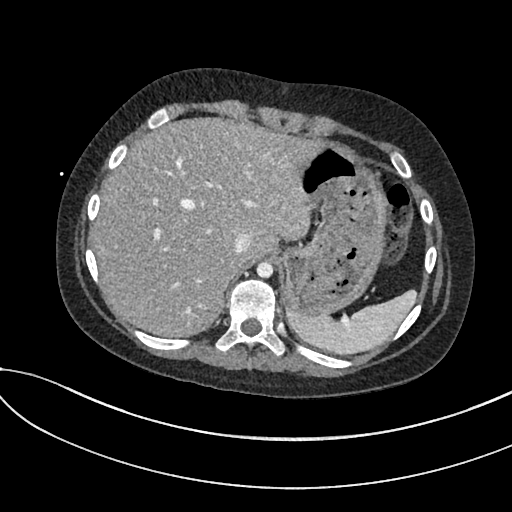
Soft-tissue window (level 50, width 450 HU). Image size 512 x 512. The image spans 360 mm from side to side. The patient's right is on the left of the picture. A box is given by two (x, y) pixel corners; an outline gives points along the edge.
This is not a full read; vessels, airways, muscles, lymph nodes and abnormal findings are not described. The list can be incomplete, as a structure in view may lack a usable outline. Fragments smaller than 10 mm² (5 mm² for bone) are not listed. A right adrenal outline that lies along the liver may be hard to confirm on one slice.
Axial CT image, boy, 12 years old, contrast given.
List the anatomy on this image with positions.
| Structure | Location |
|---|---|
| Spinal canal | (241, 319)-(261, 336) |
| Liver | outline (194, 118) (238, 120) (277, 134) (332, 143) (318, 151) (299, 175) (298, 185) (309, 209) (309, 225) (305, 234) (295, 240) (282, 235) (274, 251) (247, 260) (227, 284) (223, 308) (206, 330) (186, 337) (167, 337) (135, 326) (104, 295) (97, 259) (90, 247) (90, 226) (100, 212) (104, 180) (123, 162) (132, 143) (160, 126); 171.5 cm² |
| Spleen | outline (411, 289) (416, 291) (415, 300) (394, 334) (383, 344) (356, 353) (338, 354) (311, 345) (295, 332) (285, 311) (287, 306) (301, 314) (328, 314) (335, 320) (346, 321) (362, 308) (386, 302); 21.4 cm² |
| Stomach | outline (334, 145) (353, 152) (379, 186) (385, 207) (381, 251) (373, 277) (357, 298) (328, 313) (302, 313) (286, 303) (286, 270) (281, 256) (287, 250) (309, 244) (318, 230) (322, 213) (310, 204) (302, 191) (300, 176) (318, 153); 59.1 cm² |
| Large intestine | (381, 180)-(413, 267); 10.2 cm² |
| Bones | (86, 250)-(97, 280); (88, 195)-(100, 219); (109, 146)-(126, 168); outline (137, 331) (155, 338) (185, 340) (187, 341) (187, 343) (182, 347) (176, 349) (158, 349) (145, 344) (136, 335) (135, 333); (149, 110)-(168, 127); outline (249, 280) (264, 283) (273, 292) (274, 303) (271, 329) (282, 344) (283, 351) (279, 355) (260, 341) (236, 342) (224, 351) (216, 346) (231, 325) (230, 300) (232, 292) (240, 283) with a hole (248, 316) (255, 316) (262, 325) (262, 330) (253, 337) (245, 335) (239, 328) (241, 322); (278, 323)-(282, 330); outline (300, 346) (323, 354) (325, 356) (334, 358) (336, 360) (349, 362) (350, 364) (345, 367) (330, 367) (323, 365) (302, 354) (298, 349); outline (393, 153) (398, 154) (409, 167) (410, 175) (408, 177) (400, 174) (392, 162) (390, 156); outline (418, 305) (420, 307) (420, 310) (415, 320) (404, 332) (398, 337) (394, 338) (403, 321) (409, 313); (420, 200)-(432, 223); (425, 247)-(436, 272) |
| Skin surface | outline (194, 68) (224, 68) (282, 82) (332, 84) (366, 90) (404, 107) (431, 132) (449, 160) (465, 196) (475, 246) (473, 280) (465, 315) (453, 343) (432, 368) (406, 383) (367, 393) (323, 399) (276, 399) (176, 381) (139, 369) (108, 352) (74, 321) (62, 298) (56, 270) (56, 226) (68, 176) (94, 136) (129, 98) (163, 76) |